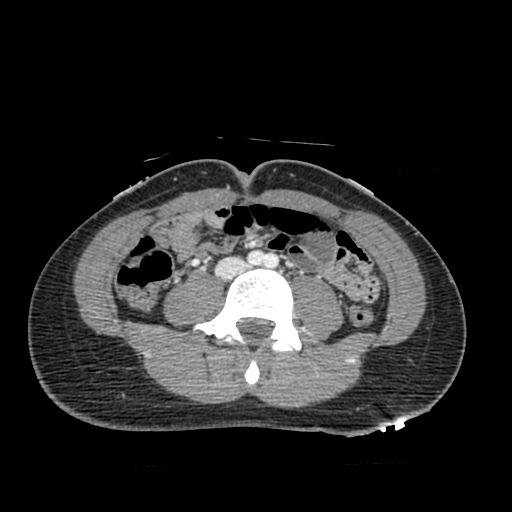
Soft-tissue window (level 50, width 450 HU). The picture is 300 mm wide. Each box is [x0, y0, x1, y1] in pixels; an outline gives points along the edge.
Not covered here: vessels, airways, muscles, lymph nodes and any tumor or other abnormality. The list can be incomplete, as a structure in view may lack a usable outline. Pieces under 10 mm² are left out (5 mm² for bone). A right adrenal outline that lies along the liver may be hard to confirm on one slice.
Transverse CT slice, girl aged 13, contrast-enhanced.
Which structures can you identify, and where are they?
Large bowel at outline 144,234 150,236 158,246 169,251 175,263 175,272 171,283 161,293 157,306 148,313 139,312 124,305 114,289 114,278 120,263; [348, 304, 374, 329]. Small bowel at outline 240,203 286,206 315,214 341,227 371,256 375,273 384,283 381,293 370,303 356,301 321,275 301,269 287,252 266,249 266,241 277,230 274,226 261,227 243,236 229,254 209,254 202,258 191,256 182,262 176,259 171,249 159,245 150,234 151,226 164,218 with a hole 200,222 221,229 226,234 224,244 201,244 201,234 191,230 with a hole 352,257 356,258 355,266 348,270 344,266. Bone at outline 258,269 278,273 291,290 292,324 301,343 298,350 293,348 279,351 272,348 275,340 271,335 275,322 270,319 241,317 236,322 236,327 243,342 233,338 230,342 226,341 226,336 218,338 213,333 207,334 203,330 195,329 197,324 212,320 222,310 230,286 236,278; [244, 361, 259, 384]. Body surface (skin) at outline 199,158 224,160 244,171 278,158 303,160 322,166 370,190 404,216 431,243 457,285 465,311 466,339 457,375 445,394 427,412 401,419 366,435 351,437 246,426 119,431 80,421 48,398 34,374 27,339 28,307 44,265 75,228 119,192 165,168.